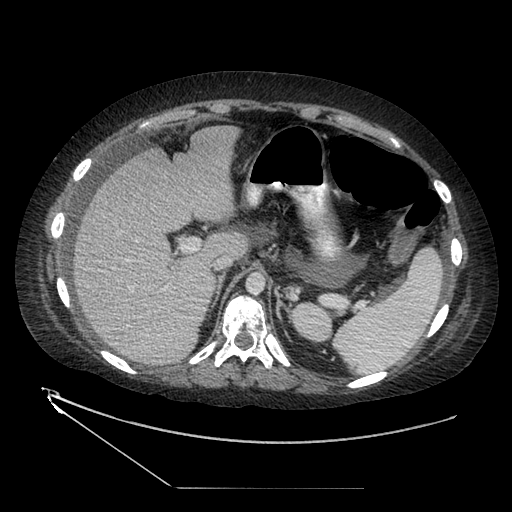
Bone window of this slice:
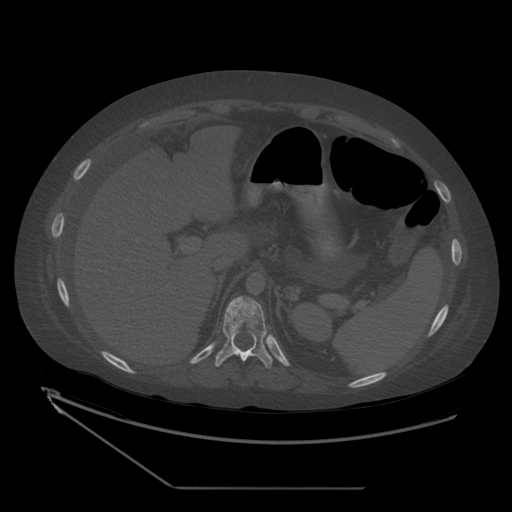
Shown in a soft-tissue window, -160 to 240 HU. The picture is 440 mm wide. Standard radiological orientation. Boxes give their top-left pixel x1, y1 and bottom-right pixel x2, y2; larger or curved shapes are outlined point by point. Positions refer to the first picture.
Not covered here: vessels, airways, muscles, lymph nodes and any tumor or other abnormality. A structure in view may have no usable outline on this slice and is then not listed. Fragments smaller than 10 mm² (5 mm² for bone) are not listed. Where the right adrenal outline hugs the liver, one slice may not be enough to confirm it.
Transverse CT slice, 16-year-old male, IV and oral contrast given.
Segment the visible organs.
- Spinal canal: x1=235 y1=331 x2=252 y2=349
- Liver: outline [215, 125, 234, 125, 238, 129, 229, 164, 233, 214, 227, 219, 211, 222, 193, 217, 185, 225, 163, 235, 169, 242, 174, 259, 197, 253, 209, 235, 222, 231, 243, 233, 247, 239, 247, 250, 243, 257, 216, 276, 191, 351, 169, 364, 141, 363, 105, 343, 84, 315, 74, 281, 78, 232, 96, 193, 120, 167, 155, 146, 160, 147, 170, 160, 175, 152, 189, 148, 190, 136, 194, 132]
- Spleen: x1=290 y1=302 x2=331 y2=341; outline [427, 246, 435, 249, 440, 258, 441, 284, 435, 309, 424, 331, 399, 359, 387, 367, 365, 374, 351, 372, 332, 344, 336, 331, 349, 319, 397, 290, 407, 279, 417, 251]
- Stomach: outline [296, 122, 310, 125, 321, 136, 324, 174, 333, 214, 347, 249, 367, 258, 353, 278, 336, 288, 325, 288, 285, 264, 286, 251, 293, 249, 302, 254, 309, 251, 300, 216, 288, 196, 279, 192, 269, 193, 250, 210, 241, 204, 248, 168, 264, 139, 273, 130]
- Large intestine: outline [337, 132, 360, 136, 419, 163, 427, 171, 430, 185, 443, 203, 414, 249, 398, 266, 388, 260, 386, 239, 401, 215, 398, 212, 385, 215, 359, 207, 330, 184, 327, 148, 330, 136]
- Left adrenal gland: outline [276, 288, 289, 309, 288, 322, 282, 310, 280, 310, 286, 336, 278, 324, 275, 316]
- Bones: x1=50 y1=212 x2=64 y2=238; x1=57 y1=278 x2=69 y2=306; outline [88, 158, 91, 160, 90, 166, 78, 180, 75, 180, 73, 177, 75, 169, 81, 162]; outline [103, 351, 107, 351, 122, 359, 135, 373, 124, 371, 111, 364, 102, 355, 101, 352]; outline [211, 343, 213, 343, 214, 345, 211, 353, 207, 357, 194, 364, 191, 364, 189, 362, 191, 358]; outline [238, 296, 246, 296, 260, 304, 264, 312, 264, 323, 269, 327, 266, 329, 267, 333, 270, 333, 276, 339, 289, 365, 286, 366, 280, 362, 267, 346, 265, 349, 272, 358, 269, 368, 257, 356, 249, 356, 245, 361, 242, 361, 238, 355, 234, 354, 227, 357, 218, 366, 214, 365, 215, 356, 227, 339, 222, 331, 225, 309, 228, 303] with a hole [244, 331, 254, 338, 254, 344, 245, 351, 234, 343, 235, 337]; outline [381, 370, 386, 373, 385, 376, 374, 383, 360, 387, 350, 387, 348, 385, 358, 378]; x1=390 y1=138 x2=399 y2=147; outline [445, 304, 448, 307, 445, 319, 442, 324, 430, 336, 428, 336, 427, 334, 433, 319, 438, 311]; outline [436, 180, 447, 187, 451, 197, 448, 202, 444, 201, 436, 190, 434, 186, 434, 182]; x1=450 y1=238 x2=462 y2=265
- Skin surface: outline [222, 70, 300, 74, 359, 88, 410, 114, 442, 144, 466, 177, 483, 210, 493, 239, 499, 281, 497, 309, 491, 330, 463, 370, 416, 393, 330, 409, 294, 411, 253, 405, 227, 409, 203, 403, 182, 403, 159, 395, 143, 395, 122, 389, 60, 363, 36, 342, 20, 312, 14, 260, 24, 212, 49, 164, 79, 128, 117, 100, 155, 84]